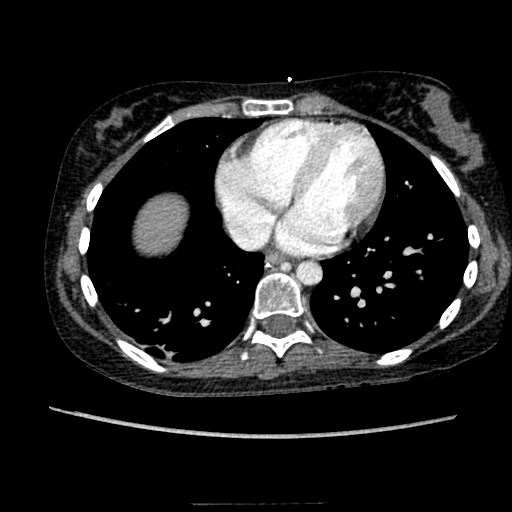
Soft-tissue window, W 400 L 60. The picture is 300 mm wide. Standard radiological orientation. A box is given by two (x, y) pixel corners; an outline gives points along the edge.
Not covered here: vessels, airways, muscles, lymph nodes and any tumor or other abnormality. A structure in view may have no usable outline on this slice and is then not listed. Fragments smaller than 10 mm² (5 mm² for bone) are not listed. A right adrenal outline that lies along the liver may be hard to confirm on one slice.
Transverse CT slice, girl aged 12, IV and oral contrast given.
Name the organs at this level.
Spinal canal, right lung, left lung, heart, esophagus, right breast, left breast and liver.
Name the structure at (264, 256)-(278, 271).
Esophagus.
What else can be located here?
Spinal canal: (265, 314)-(292, 335)
Right lung: outline (198, 118) (259, 121) (257, 126) (244, 131) (225, 146) (213, 170) (212, 188) (213, 205) (221, 220) (223, 234) (240, 250) (261, 254) (263, 269) (253, 290) (251, 305) (236, 335) (210, 355) (181, 361) (176, 358) (181, 349) (169, 349) (164, 341) (142, 343) (114, 321) (90, 276) (88, 249) (98, 201) (124, 166) (151, 140) (187, 120) with a hole (162, 187) (182, 187) (189, 192) (194, 205) (192, 224) (173, 254) (159, 264) (145, 264) (131, 254) (127, 230) (137, 205) (149, 193) with a hole (197, 305) (202, 308) (202, 316) (214, 320) (213, 330) (193, 323) (195, 319) (191, 311) with a hole (169, 309) (173, 312) (172, 320) (161, 326) (159, 333) (153, 332) (151, 330) (158, 324) (157, 317) (166, 315)
Left lung: outline (371, 124) (400, 138) (430, 163) (449, 189) (467, 234) (467, 260) (461, 282) (438, 319) (416, 339) (395, 349) (377, 352) (358, 349) (331, 337) (318, 324) (310, 307) (312, 295) (324, 278) (322, 263) (349, 252) (359, 244) (376, 224) (384, 204) (388, 188) (386, 163) (369, 129) with a hole (405, 179) (416, 186) (409, 190) (403, 184) with a hole (429, 231) (436, 238) (442, 236) (444, 239) (426, 247) (425, 256) (401, 255) (406, 245) (418, 247) (426, 243) (425, 236) with a hole (368, 245) (376, 250) (365, 258) (363, 254) with a hole (419, 267) (423, 270) (423, 282) (413, 272) with a hole (386, 269) (393, 271) (392, 280) (398, 286) (377, 294) (374, 288) (383, 281) (381, 275) with a hole (354, 284) (362, 289) (362, 296) (366, 299) (364, 308) (358, 308) (349, 296) (349, 289)
Heart: outline (298, 117) (344, 119) (363, 125) (375, 142) (385, 171) (383, 200) (371, 226) (352, 247) (322, 259) (288, 257) (271, 243) (257, 250) (243, 249) (230, 236) (216, 199) (215, 173) (223, 152) (236, 139) (268, 120)
Right breast: outline (167, 82) (202, 83) (210, 92) (202, 101) (163, 117) (111, 159) (78, 194) (64, 193) (59, 187) (60, 172) (68, 146) (81, 124) (99, 107) (122, 94)
Left breast: outline (359, 72) (411, 73) (442, 82) (459, 101) (485, 143) (497, 173) (498, 191) (491, 197) (480, 196) (432, 147) (403, 129) (325, 92) (325, 81)
Liver: outline (165, 191) (179, 193) (187, 200) (190, 208) (189, 219) (179, 244) (173, 250) (160, 256) (146, 258) (140, 255) (133, 246) (132, 225) (141, 206) (152, 196)
Skeleton: (78, 228)-(89, 253); (81, 276)-(96, 305); (86, 184)-(101, 210); outline (120, 341) (124, 341) (147, 354) (157, 365) (163, 368) (163, 370) (153, 370) (130, 357) (120, 347); outline (168, 116) (171, 118) (173, 124) (154, 137) (145, 141) (144, 139) (146, 136) (163, 122); (244, 100)-(292, 115); (244, 320)-(253, 339); outline (259, 331) (265, 335) (278, 339) (284, 338) (297, 331) (302, 331) (310, 340) (308, 342) (297, 341) (292, 343) (284, 351) (282, 355) (279, 356) (270, 346) (263, 343) (252, 341) (254, 334); (253, 273)-(303, 318); (378, 349)-(410, 364); outline (432, 157) (437, 158) (453, 176) (459, 190) (458, 195) (454, 193) (439, 173) (432, 161); outline (457, 299) (460, 303) (456, 314) (446, 326) (441, 327) (440, 319) (443, 313); (464, 262)-(477, 286); (468, 226)-(480, 247)
Outer skin contour: outline (364, 70) (412, 72) (444, 84) (473, 121) (491, 157) (510, 211) (511, 272) (510, 299) (497, 337) (484, 353) (447, 371) (395, 383) (276, 395) (176, 397) (143, 391) (115, 381) (87, 367) (70, 352) (54, 326) (48, 307) (44, 287) (44, 240) (62, 158) (70, 139) (92, 112) (119, 94) (159, 82) (276, 83)